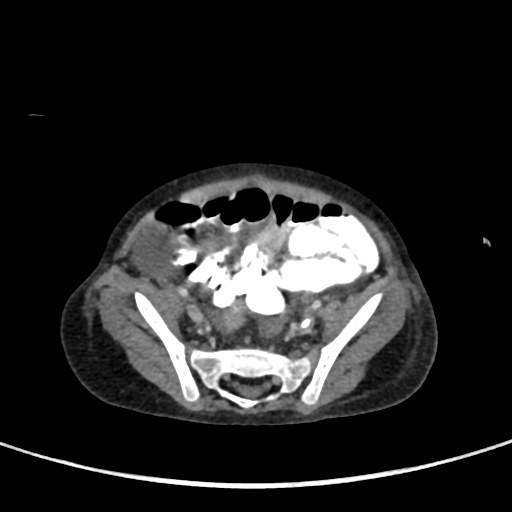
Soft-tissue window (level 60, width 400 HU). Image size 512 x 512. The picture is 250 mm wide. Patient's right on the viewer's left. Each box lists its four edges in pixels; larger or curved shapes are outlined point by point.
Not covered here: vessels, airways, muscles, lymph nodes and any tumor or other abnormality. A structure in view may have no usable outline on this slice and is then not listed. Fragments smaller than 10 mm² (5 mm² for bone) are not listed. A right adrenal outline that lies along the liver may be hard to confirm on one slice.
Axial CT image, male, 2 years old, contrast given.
Outlined structures:
[{"structure": "small bowel", "location": ["outline (250, 185) (264, 189) (271, 196) (282, 193) (295, 200) (321, 205) (326, 202) (339, 204) (354, 215) (371, 236) (378, 251) (377, 266) (369, 274) (349, 283) (334, 284) (319, 293) (304, 289) (294, 292) (283, 290) (285, 306) (272, 315) (249, 309) (243, 295) (226, 307) (216, 307) (205, 284) (186, 278) (194, 263) (175, 266) (170, 262) (176, 231) (156, 221) (153, 213) (169, 200) (202, 203)"]},
{"structure": "large bowel", "location": ["left=221, top=298, right=245, bottom=333"]},
{"structure": "bone", "location": ["outline (137, 292) (148, 300) (170, 332) (183, 345) (185, 362) (198, 393) (194, 400) (189, 400) (184, 396) (178, 375) (164, 343) (146, 321) (137, 306) (135, 299) (135, 294)", "outline (195, 350) (201, 352) (259, 350) (283, 356) (292, 361) (305, 358) (309, 362) (309, 372) (296, 388) (286, 393) (283, 398) (272, 399) (260, 408) (255, 404) (244, 407) (222, 395) (215, 387) (209, 387) (205, 383) (202, 375) (191, 362) (192, 353) with a hole (229, 371) (241, 375) (273, 373) (281, 377) (282, 388) (270, 396) (253, 401) (239, 398) (217, 387) (219, 377)", "outline (376, 294) (380, 294) (381, 296) (375, 309) (365, 323) (346, 342) (336, 356) (323, 381) (317, 398) (312, 403) (305, 402) (302, 399) (302, 396) (312, 380) (322, 348) (333, 341) (361, 307)"]},
{"structure": "body surface (skin)", "location": ["outline (250, 160) (301, 166) (332, 176) (374, 202) (397, 229) (425, 287) (437, 327) (437, 346) (429, 372) (406, 399) (378, 411) (311, 423) (210, 425) (147, 415) (107, 403) (93, 395) (70, 368) (60, 340) (62, 312) (74, 289) (98, 262) (120, 219) (149, 192) (183, 174) (208, 166)"]}]